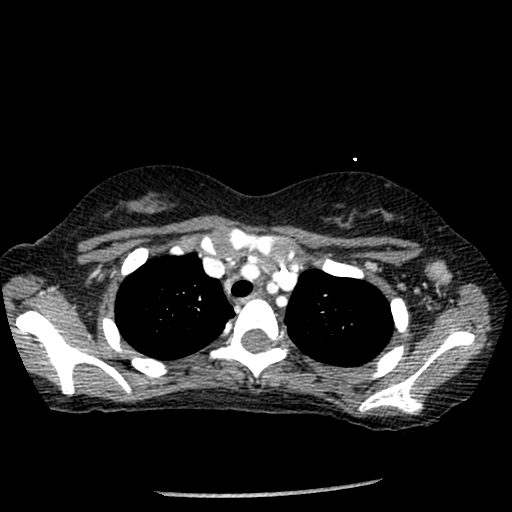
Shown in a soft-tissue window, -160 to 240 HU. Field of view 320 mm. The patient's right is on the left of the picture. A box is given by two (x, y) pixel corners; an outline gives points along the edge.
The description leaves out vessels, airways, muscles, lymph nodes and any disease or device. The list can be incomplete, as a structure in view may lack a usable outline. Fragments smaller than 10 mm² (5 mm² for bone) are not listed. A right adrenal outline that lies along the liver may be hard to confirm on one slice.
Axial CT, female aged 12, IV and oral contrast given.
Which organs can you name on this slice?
Right breast, right lung, esophagus, spinal canal, left lung and left breast.
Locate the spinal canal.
Outline (252, 329) (259, 329) (263, 331) (270, 340) (269, 345) (261, 353) (256, 355) (253, 355) (247, 351) (241, 342) (243, 334).
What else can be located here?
- Right breast: outline (147, 192) (159, 192) (165, 194) (173, 198) (177, 203) (173, 207) (162, 211) (140, 215) (118, 215) (107, 220) (102, 219) (102, 216) (114, 205) (133, 196)
- Right lung: outline (189, 254) (197, 257) (207, 277) (219, 283) (232, 315) (214, 338) (191, 353) (168, 358) (147, 355) (125, 338) (116, 322) (116, 300) (120, 288) (129, 276) (149, 262)
- Esophagus: (238, 288)-(262, 304)
- Left lung: outline (308, 270) (359, 280) (375, 288) (385, 299) (391, 315) (391, 333) (387, 342) (370, 359) (357, 365) (338, 365) (312, 357) (293, 341) (285, 320) (286, 311) (300, 276)
- Left breast: outline (343, 203) (379, 206) (392, 211) (398, 216) (398, 218) (396, 221) (389, 223) (380, 221) (373, 217) (366, 217) (349, 230) (335, 229) (322, 223) (318, 219) (320, 215) (328, 208)
- Bones: outline (28, 311) (35, 311) (43, 316) (58, 331) (68, 345) (112, 367) (128, 385) (129, 391) (126, 391) (112, 376) (99, 366) (92, 363) (79, 362) (74, 365) (72, 370) (74, 390) (72, 393) (65, 393) (62, 389) (58, 373) (38, 337) (30, 332) (21, 332) (16, 325) (16, 319); outline (105, 318) (110, 319) (117, 329) (119, 335) (119, 346) (121, 349) (120, 351) (115, 350) (106, 339) (103, 330) (103, 320); outline (139, 248) (144, 248) (147, 251) (147, 257) (145, 261) (132, 271) (123, 274) (121, 269) (125, 259) (132, 252); outline (134, 358) (152, 359) (159, 362) (164, 367) (165, 372) (157, 377) (149, 376) (137, 369) (132, 364) (132, 360); (171, 246)-(182, 253); (201, 237)-(215, 254); outline (255, 299) (263, 300) (271, 308) (277, 324) (278, 333) (276, 338) (272, 339) (260, 327) (249, 329) (240, 338) (242, 347) (252, 354) (258, 354) (273, 348) (286, 351) (282, 359) (268, 364) (256, 376) (246, 365) (235, 359) (213, 357) (211, 354) (213, 351) (227, 347) (231, 343) (234, 327) (240, 313) (236, 308) (241, 311) (247, 303); outline (236, 229) (247, 236) (256, 238) (268, 236) (270, 237) (272, 241) (269, 251) (266, 254) (257, 247) (253, 247) (251, 249) (248, 245) (243, 245) (237, 249) (235, 248) (230, 239) (232, 231); outline (327, 259) (339, 264) (352, 266) (360, 270) (363, 275) (361, 277) (334, 275) (323, 269) (323, 266); outline (456, 331) (468, 332) (474, 336) (474, 339) (467, 346) (457, 345) (442, 352) (414, 380) (410, 387) (409, 394) (412, 399) (420, 404) (417, 409) (410, 412) (396, 405) (385, 404) (367, 409) (360, 409) (362, 403) (374, 394) (398, 384) (412, 376) (422, 367) (446, 339); outline (400, 346) (403, 347) (403, 350) (400, 359) (397, 363) (387, 373) (379, 377) (374, 377) (373, 375) (378, 370) (378, 362) (380, 359) (394, 348); outline (394, 299) (400, 299) (403, 302) (407, 312) (407, 325) (403, 331) (400, 331) (396, 326) (392, 314) (390, 305) (392, 300)
- Skin surface: outline (156, 164) (191, 168) (247, 194) (266, 194) (313, 176) (357, 170) (387, 178) (421, 197) (482, 254) (507, 294) (495, 344) (470, 393) (433, 423) (400, 431) (374, 431) (325, 415) (300, 413) (255, 413) (230, 409) (70, 413) (51, 406) (34, 383) (12, 333) (1, 298) (1, 253) (49, 232) (104, 180) (132, 168)